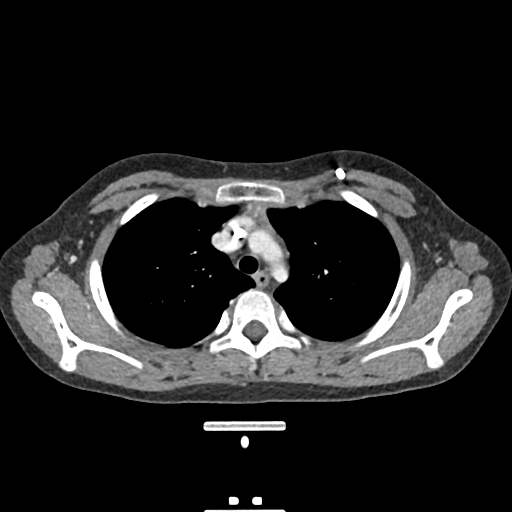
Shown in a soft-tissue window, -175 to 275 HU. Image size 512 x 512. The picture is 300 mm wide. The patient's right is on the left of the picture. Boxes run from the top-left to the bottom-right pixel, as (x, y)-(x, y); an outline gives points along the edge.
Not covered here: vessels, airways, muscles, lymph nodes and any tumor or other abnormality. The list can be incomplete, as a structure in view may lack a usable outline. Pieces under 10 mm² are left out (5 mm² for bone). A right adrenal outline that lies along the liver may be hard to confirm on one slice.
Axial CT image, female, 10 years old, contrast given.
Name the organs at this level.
Right lung, spinal canal, esophagus, thymus and left lung.
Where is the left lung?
Outline (326, 201) (343, 202) (374, 218) (391, 237) (399, 260) (397, 280) (381, 314) (362, 331) (343, 339) (321, 339) (305, 333) (290, 320) (274, 296) (277, 288) (290, 277) (292, 266) (290, 250) (272, 224) (269, 211) (302, 210).
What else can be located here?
- Right lung: outline (171, 198) (187, 199) (200, 208) (236, 207) (235, 213) (211, 235) (210, 242) (243, 276) (254, 282) (252, 287) (228, 302) (208, 334) (185, 347) (169, 347) (129, 330) (114, 312) (102, 276) (104, 257) (118, 230) (149, 206)
- Spinal canal: outline (253, 320) (260, 322) (265, 327) (264, 335) (256, 340) (250, 339) (244, 333) (244, 329) (247, 324)
- Esophagus: (253, 271)-(269, 288)
- Thymus: (255, 216)-(265, 225)
- Bones: outline (36, 292) (48, 293) (58, 303) (67, 326) (74, 335) (85, 342) (112, 349) (129, 356) (138, 361) (141, 364) (141, 367) (137, 367) (110, 353) (83, 349) (75, 357) (74, 369) (67, 370) (63, 368) (60, 365) (63, 353) (60, 338) (53, 323) (50, 321) (50, 315) (32, 301) (32, 296); outline (95, 260) (99, 266) (103, 289) (118, 330) (116, 330) (106, 321) (98, 309) (92, 296) (89, 283) (89, 271) (92, 262); outline (151, 194) (154, 194) (156, 196) (156, 198) (151, 203) (125, 222) (121, 223) (122, 216) (134, 203) (141, 198); outline (251, 290) (262, 292) (269, 298) (277, 326) (285, 336) (299, 342) (300, 346) (298, 348) (277, 346) (262, 356) (255, 357) (253, 360) (248, 353) (234, 347) (217, 351) (210, 350) (210, 345) (213, 342) (222, 338) (230, 331) (239, 298) with a hole (251, 319) (261, 321) (268, 329) (267, 334) (255, 347) (241, 333) (242, 328); outline (239, 182) (249, 182) (256, 184) (266, 183) (272, 187) (280, 189) (283, 194) (283, 200) (220, 200) (216, 198) (218, 189) (221, 186) (225, 186) (228, 184) (233, 185); (216, 311)-(229, 333); (279, 311)-(293, 330); outline (345, 191) (350, 191) (364, 199) (375, 210) (376, 215) (372, 215) (347, 201) (342, 195) (342, 192); outline (406, 262) (408, 263) (410, 269) (410, 281) (407, 296) (398, 316) (391, 326) (379, 337) (372, 341) (359, 345) (358, 344) (368, 335) (388, 307) (396, 289) (400, 274); outline (460, 289) (468, 289) (472, 293) (472, 297) (468, 302) (461, 305) (454, 311) (449, 319) (449, 324) (446, 330) (437, 343) (437, 352) (442, 360) (440, 365) (437, 367) (430, 367) (427, 364) (427, 359) (424, 352) (418, 347) (402, 348) (362, 361) (363, 358) (372, 352) (388, 346) (418, 340) (428, 334) (439, 323) (448, 298)
- Skin surface: outline (330, 150) (368, 152) (398, 164) (488, 236) (510, 259) (510, 304) (473, 358) (449, 379) (412, 391) (351, 401) (148, 403) (79, 389) (51, 377) (24, 352) (1, 320) (1, 252) (50, 215) (103, 168) (130, 156) (152, 152) (171, 152) (231, 163) (275, 163)